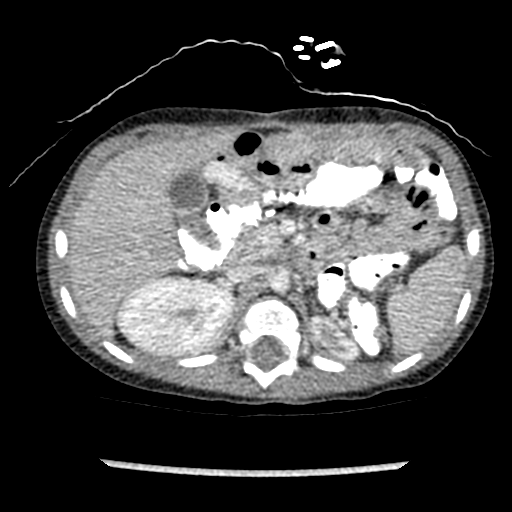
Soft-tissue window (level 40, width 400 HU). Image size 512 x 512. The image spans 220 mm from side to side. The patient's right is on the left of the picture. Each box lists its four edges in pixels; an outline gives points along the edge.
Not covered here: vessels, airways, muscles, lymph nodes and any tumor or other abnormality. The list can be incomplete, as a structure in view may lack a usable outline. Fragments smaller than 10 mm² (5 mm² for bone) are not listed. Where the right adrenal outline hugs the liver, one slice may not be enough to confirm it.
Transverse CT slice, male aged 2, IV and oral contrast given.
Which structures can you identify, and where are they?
| Label | Position |
|---|---|
| Liver | outline (235, 130) (238, 131) (211, 155) (178, 171) (168, 183) (166, 194) (176, 231) (177, 259) (160, 274) (137, 281) (121, 295) (114, 308) (112, 338) (103, 337) (76, 292) (70, 259) (76, 219) (95, 177) (115, 157) (129, 150) |
| Right kidney | outline (159, 279) (188, 279) (220, 286) (231, 293) (233, 307) (229, 320) (213, 344) (192, 354) (166, 354) (142, 349) (123, 333) (118, 324) (118, 311) (124, 298) (134, 288) |
| Gallbladder | outline (190, 169) (194, 169) (206, 185) (208, 197) (202, 214) (222, 243) (218, 251) (199, 243) (179, 224) (174, 212) (170, 196) (170, 185) (177, 175) |
| Large intestine | outline (432, 158) (442, 163) (457, 203) (458, 214) (452, 220) (441, 217) (435, 192) (430, 187) (410, 182) (372, 189) (338, 207) (282, 213) (261, 219) (236, 236) (224, 262) (215, 269) (190, 273) (179, 265) (178, 228) (199, 247) (217, 254) (223, 251) (224, 242) (206, 216) (206, 209) (214, 200) (248, 204) (257, 200) (264, 188) (304, 186) (318, 166) (327, 161) (419, 168); outline (400, 249) (411, 251) (410, 262) (406, 268) (379, 283) (377, 314) (387, 335) (381, 348) (371, 355) (318, 298) (316, 276) (325, 266) (339, 259) |
| Small intestine | outline (246, 129) (295, 134) (389, 136) (417, 146) (427, 159) (419, 165) (410, 165) (325, 157) (301, 183) (263, 183) (254, 197) (244, 200) (216, 198) (200, 168); outline (409, 186) (429, 190) (433, 194) (437, 218) (452, 225) (451, 236) (443, 245) (421, 252) (415, 252) (411, 246) (400, 246) (335, 257) (318, 267) (308, 289) (296, 267) (279, 262) (280, 254) (298, 232) (298, 218) (326, 210) (338, 211) (365, 196) |
| Duodenum | left=227, top=227, right=270, bottom=265 |
| Spinal canal | left=250, top=335, right=284, bottom=371 |
| Pancreas | left=265, top=225, right=281, bottom=247 |
| Left kidney | outline (315, 317) (322, 317) (333, 322) (352, 339) (358, 350) (353, 359) (349, 360) (339, 357) (332, 353) (320, 341) (313, 332) (310, 325) (310, 321) |
| Spleen | outline (449, 246) (458, 247) (464, 259) (463, 282) (457, 300) (445, 323) (433, 337) (410, 355) (398, 357) (394, 353) (394, 335) (387, 310) (392, 293) (410, 274) |
| Skeleton | left=55, top=230, right=67, bottom=257; left=61, top=287, right=75, bottom=316; left=104, top=342, right=132, bottom=362; left=179, top=354, right=216, bottom=367; outline (267, 300) (281, 302) (293, 312) (298, 323) (295, 330) (300, 337) (295, 356) (296, 369) (289, 375) (278, 375) (264, 387) (253, 375) (244, 370) (245, 362) (253, 364) (263, 372) (269, 372) (288, 360) (290, 351) (274, 335) (260, 335) (250, 345) (241, 341) (240, 333) (247, 328) (244, 319) (249, 309) (253, 305); left=313, top=356, right=344, bottom=371; left=392, top=353, right=421, bottom=372; left=456, top=292, right=470, bottom=322; left=467, top=229, right=479, bottom=255 |
| Outer skin contour | outline (319, 104) (380, 105) (420, 116) (453, 139) (477, 180) (491, 225) (491, 289) (473, 333) (437, 375) (415, 387) (357, 401) (245, 406) (131, 387) (94, 368) (63, 341) (52, 325) (40, 296) (36, 244) (42, 217) (54, 190) (89, 142) (126, 117) (161, 107) (274, 111) |